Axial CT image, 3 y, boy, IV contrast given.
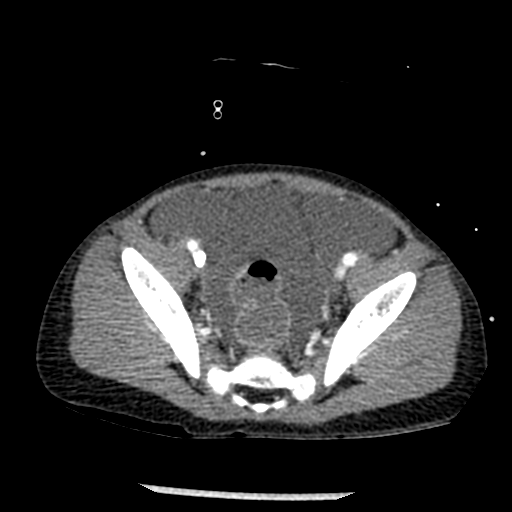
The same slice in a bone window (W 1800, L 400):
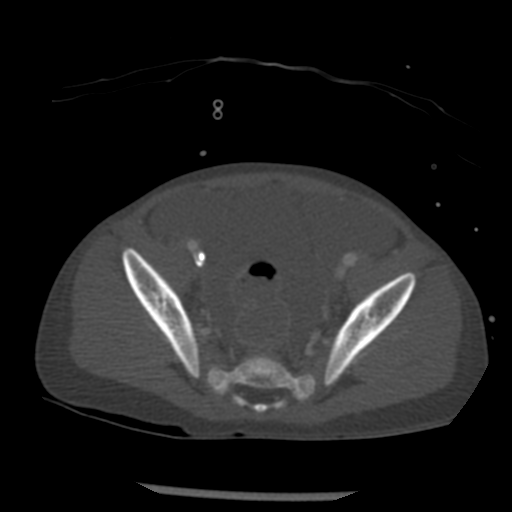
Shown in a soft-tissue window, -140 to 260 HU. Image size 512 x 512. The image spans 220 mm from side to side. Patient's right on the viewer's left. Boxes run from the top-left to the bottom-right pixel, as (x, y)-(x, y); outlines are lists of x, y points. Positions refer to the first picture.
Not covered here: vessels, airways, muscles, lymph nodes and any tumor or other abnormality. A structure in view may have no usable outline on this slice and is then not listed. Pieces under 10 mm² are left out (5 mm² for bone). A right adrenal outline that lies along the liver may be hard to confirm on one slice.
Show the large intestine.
Outline (260, 257) (269, 258) (278, 265) (281, 276) (278, 297) (287, 304) (291, 315) (290, 330) (286, 339) (277, 347) (270, 349) (252, 347) (238, 339) (234, 331) (237, 309) (229, 290) (230, 280) (235, 272) (246, 262); 8.1 cm².
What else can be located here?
Bones: outline (128, 247) (133, 248) (151, 264) (178, 295) (192, 324) (198, 345) (198, 377) (191, 375) (176, 357) (171, 346) (163, 339) (162, 333) (134, 295) (122, 263) (122, 252); outline (255, 356) (266, 357) (279, 363) (293, 377) (310, 374) (315, 380) (313, 392) (300, 400) (287, 387) (262, 387) (231, 382) (228, 388) (221, 394) (217, 393) (208, 383) (207, 374) (212, 367) (230, 372) (247, 359); (230, 394)-(245, 406); (252, 403)-(269, 412); (271, 399)-(284, 408); outline (405, 272) (415, 275) (415, 285) (403, 309) (351, 361) (335, 381) (326, 385) (324, 374) (332, 343) (350, 312) (370, 292)
Skin surface: outline (236, 163) (307, 166) (353, 179) (392, 203) (449, 257) (477, 301) (486, 343) (481, 374) (451, 418) (427, 429) (367, 438) (201, 438) (171, 427) (74, 405) (58, 398) (46, 387) (36, 361) (38, 331) (56, 278) (82, 240) (104, 220) (155, 188) (191, 172)